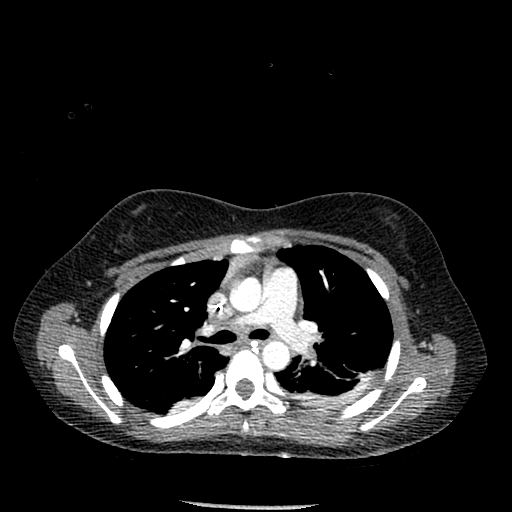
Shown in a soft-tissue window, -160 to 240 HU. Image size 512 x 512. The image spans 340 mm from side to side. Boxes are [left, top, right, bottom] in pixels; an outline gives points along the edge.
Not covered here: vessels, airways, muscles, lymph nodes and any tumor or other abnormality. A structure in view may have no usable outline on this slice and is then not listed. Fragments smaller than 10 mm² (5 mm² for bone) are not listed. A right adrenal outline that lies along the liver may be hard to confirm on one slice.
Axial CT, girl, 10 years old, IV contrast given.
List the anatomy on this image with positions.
The spinal canal is at outline 243,379 249,380 253,385 252,393 246,397 237,393 236,390 237,382. The right lung is at outline 203,260 224,260 227,268 219,285 207,298 206,317 194,330 192,338 181,340 173,356 177,358 205,346 214,348 226,361 213,373 213,383 204,394 184,396 164,412 140,407 122,394 104,361 106,333 116,308 130,289 152,274; [208, 330, 229, 343]. The left lung is at outline 296,246 323,246 334,250 367,275 385,304 391,321 391,345 381,366 364,370 347,368 352,375 341,377 319,356 316,348 326,339 318,324 304,316 304,296 297,272 278,256 280,250 with a hole 322,268 328,279 329,292 318,273; outline 308,366 312,368 318,366 335,379 350,382 351,386 345,391 334,394 320,393 309,389 298,391 296,389 288,389 278,378 278,374 281,372 287,372 290,374 291,379 296,379. Thymus at outline 239,255 256,255 257,258 241,267 227,282 224,284 222,283 232,258. The esophagus is at [246, 339, 262, 349]. The right breast is at outline 150,189 185,191 226,202 242,211 241,225 230,233 146,251 106,269 81,269 76,255 90,229 124,198. The left breast is at outline 350,192 394,199 420,217 435,238 443,259 443,273 434,286 424,288 410,283 383,255 361,241 296,227 288,218 290,208 301,200. Skeleton at outline 64,344 68,345 73,351 79,370 88,386 97,396 98,399 110,411 113,412 119,418 120,421 115,423 111,420 106,411 97,403 88,391 80,378 80,373 74,365 69,360 64,359 58,353 59,347; outline 115,295 117,295 118,297 117,303 109,323 102,333 100,331 100,319 102,312 108,301; outline 105,376 112,382 118,391 121,397 120,405 116,404 109,397 105,390 102,383 102,378; outline 243,350 249,350 257,359 265,377 273,378 282,393 270,393 285,407 284,411 274,413 262,404 256,404 252,408 246,409 230,404 218,414 210,415 207,411 203,411 186,422 171,427 161,428 152,423 152,420 156,418 182,412 191,404 197,403 213,387 216,377 226,374 234,356 with a hole 246,377 253,383 254,391 244,401 235,391 235,385 238,380; [231, 240, 251, 253]; outline 374,390 378,390 379,395 376,400 366,410 350,417 344,417 345,412 349,406; outline 418,377 423,378 426,383 420,391 409,393 391,412 377,423 366,430 361,429 361,427 366,422 369,422 379,417 391,408 414,380; outline 368,270 374,272 385,284 388,291 387,297 384,297 379,292 370,278; outline 396,342 399,344 400,350 398,362 395,370 388,379 386,377 388,371 388,362 392,347. Outer skin contour at outline 150,189 192,192 249,208 270,208 337,192 379,194 406,205 433,234 483,341 485,366 467,399 450,421 430,437 398,451 366,459 137,453 97,441 68,425 44,399 24,363 14,336 16,318 41,276 104,214 126,197.